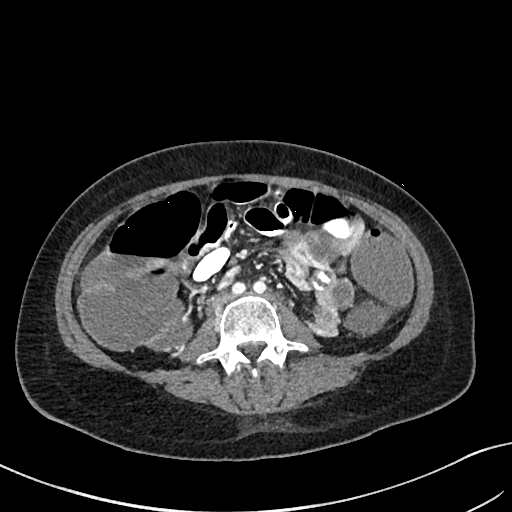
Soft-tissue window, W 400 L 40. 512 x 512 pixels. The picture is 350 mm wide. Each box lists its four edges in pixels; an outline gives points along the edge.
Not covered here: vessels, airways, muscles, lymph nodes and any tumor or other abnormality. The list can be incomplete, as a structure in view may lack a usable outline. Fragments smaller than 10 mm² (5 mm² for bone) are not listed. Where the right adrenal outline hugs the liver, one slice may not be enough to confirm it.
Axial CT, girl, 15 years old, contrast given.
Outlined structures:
- Large intestine: outline (181, 189) (197, 193) (203, 206) (199, 227) (182, 252) (176, 270) (177, 295) (188, 311) (193, 325) (192, 336) (170, 352) (147, 346) (123, 351) (100, 345) (85, 330) (78, 311) (77, 293) (82, 270) (99, 253) (110, 230) (122, 218) (143, 204); outline (373, 227) (393, 235) (405, 249) (413, 273) (413, 293) (409, 303) (376, 331) (355, 333) (346, 326) (345, 316) (354, 306) (371, 296) (352, 274) (351, 252) (365, 231); 90.2 cm²
- Small intestine: outline (229, 180) (261, 181) (280, 190) (304, 187) (340, 198) (364, 219) (363, 231) (347, 257) (354, 300) (350, 308) (337, 313) (340, 323) (336, 336) (318, 335) (303, 322) (305, 318) (313, 319) (315, 294) (299, 290) (284, 276) (284, 262) (276, 249) (280, 238) (261, 234) (243, 219) (244, 211) (255, 204) (272, 208) (276, 201) (273, 195) (248, 203) (228, 203) (229, 215) (237, 222) (226, 242) (231, 253) (229, 259) (206, 281) (179, 278) (181, 257) (204, 226) (212, 188); outline (237, 264) (241, 267) (241, 272) (233, 277) (232, 282) (227, 287) (220, 291) (217, 291) (218, 284) (224, 272); 66.1 cm²
- Bones: outline (245, 296) (257, 296) (266, 300) (275, 310) (284, 338) (289, 342) (303, 344) (307, 349) (305, 351) (289, 349) (280, 366) (267, 358) (259, 361) (258, 358) (267, 344) (262, 340) (250, 340) (236, 346) (236, 349) (248, 361) (238, 362) (229, 373) (218, 357) (208, 359) (202, 357) (198, 362) (199, 357) (212, 352) (220, 344) (219, 326) (226, 307)
- Skin surface: outline (214, 140) (272, 140) (335, 154) (387, 178) (433, 216) (457, 251) (473, 300) (475, 368) (469, 386) (458, 398) (431, 413) (355, 441) (301, 455) (253, 461) (193, 461) (128, 451) (53, 421) (33, 407) (22, 389) (16, 368) (16, 328) (28, 276) (55, 223) (79, 195) (115, 168) (172, 146)